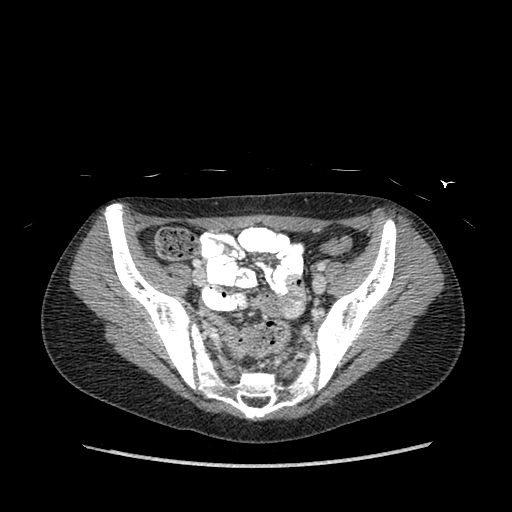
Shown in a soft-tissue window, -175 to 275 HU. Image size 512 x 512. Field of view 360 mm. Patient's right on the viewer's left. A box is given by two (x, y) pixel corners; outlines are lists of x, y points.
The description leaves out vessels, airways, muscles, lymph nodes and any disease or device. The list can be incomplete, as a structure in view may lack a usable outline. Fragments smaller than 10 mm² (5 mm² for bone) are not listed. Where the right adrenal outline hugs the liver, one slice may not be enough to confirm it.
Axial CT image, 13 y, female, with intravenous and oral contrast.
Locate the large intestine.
At (151, 227)-(199, 261); outline (293, 277) (303, 281) (305, 307) (299, 315) (287, 321) (290, 335) (283, 353) (279, 356) (254, 354) (238, 358) (234, 356) (222, 335) (207, 319) (206, 314) (214, 312) (237, 327) (258, 324) (263, 320) (264, 315) (259, 309) (250, 308) (247, 300) (262, 294) (284, 297) (289, 292) (288, 283); (319, 235)-(351, 254); about 28.1 cm² on this slice.
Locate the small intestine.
Outline (253, 227) (267, 228) (298, 242) (303, 252) (302, 273) (291, 274) (287, 278) (286, 293) (281, 295) (268, 284) (264, 272) (254, 263) (261, 261) (274, 268) (279, 263) (276, 255) (247, 251) (238, 263) (255, 272) (257, 284) (250, 288) (235, 289) (245, 297) (241, 307) (231, 311) (211, 309) (202, 299) (202, 291) (207, 282) (207, 260) (202, 255) (201, 235) (205, 232) (236, 234); about 27.9 cm² on this slice.
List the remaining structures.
- Skeleton: outline (116, 203) (121, 206) (126, 243) (136, 269) (154, 289) (175, 298) (188, 316) (186, 329) (194, 360) (197, 353) (191, 333) (194, 324) (202, 335) (203, 348) (212, 368) (224, 385) (239, 384) (244, 373) (264, 373) (273, 375) (276, 387) (288, 388) (296, 382) (313, 352) (316, 358) (315, 376) (310, 382) (313, 393) (308, 392) (293, 405) (284, 405) (252, 418) (228, 402) (206, 397) (199, 389) (195, 361) (192, 363) (195, 388) (191, 387) (170, 359) (147, 310) (126, 290) (117, 276) (105, 215) (106, 208) with a hole (241, 394) (250, 397) (269, 395) (271, 398) (262, 408) (254, 408) (241, 400); outline (388, 220) (393, 222) (396, 230) (391, 283) (361, 322) (359, 330) (353, 336) (351, 344) (329, 379) (318, 389) (320, 374) (320, 354) (316, 343) (318, 329) (332, 306) (342, 296) (356, 289) (369, 275) (379, 251) (383, 226)
- Outer skin contour: outline (291, 192) (340, 192) (385, 198) (412, 211) (435, 234) (461, 290) (465, 329) (461, 351) (453, 368) (434, 389) (401, 407) (303, 439) (279, 443) (236, 443) (172, 429) (137, 417) (84, 394) (59, 373) (42, 338) (40, 318) (44, 294) (63, 251) (98, 207) (128, 196) (211, 198)